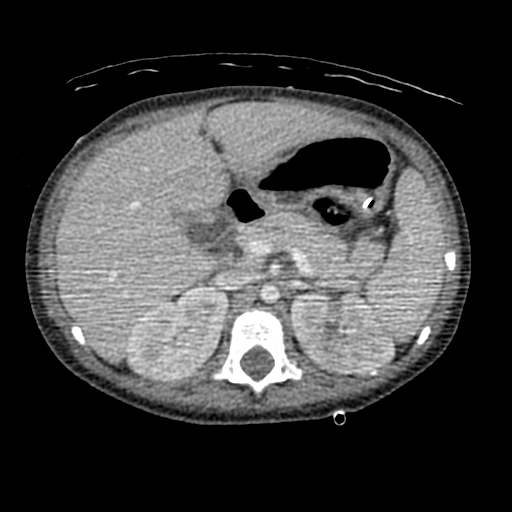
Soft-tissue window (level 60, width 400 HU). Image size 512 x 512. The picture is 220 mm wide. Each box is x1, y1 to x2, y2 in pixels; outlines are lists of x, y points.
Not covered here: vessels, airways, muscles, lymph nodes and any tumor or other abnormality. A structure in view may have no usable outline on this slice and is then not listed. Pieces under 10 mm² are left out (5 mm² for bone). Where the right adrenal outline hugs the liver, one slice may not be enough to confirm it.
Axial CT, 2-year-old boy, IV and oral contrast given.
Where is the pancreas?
Outline [285, 211, 299, 214, 317, 229, 336, 235, 348, 246, 359, 239, 381, 244, 384, 256, 380, 266, 363, 280, 355, 275, 340, 279, 322, 279, 314, 274, 298, 246, 278, 249, 267, 239, 249, 240, 246, 237, 244, 231, 249, 225].
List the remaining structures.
Spinal canal: outline [254, 347, 264, 348, 271, 355, 272, 358, 272, 366, 270, 371, 260, 378, 255, 378, 247, 375, 241, 366, 242, 357, 248, 350]
Liver: outline [242, 101, 278, 102, 328, 112, 370, 126, 376, 135, 349, 132, 319, 135, 247, 171, 225, 193, 220, 212, 213, 222, 195, 220, 185, 229, 186, 238, 210, 253, 218, 264, 217, 269, 146, 311, 127, 335, 122, 362, 115, 366, 105, 361, 93, 350, 84, 332, 65, 310, 58, 288, 55, 241, 74, 183, 92, 159, 140, 130, 182, 114]
Gallbladder: outline [220, 216, 223, 218, 224, 228, 220, 235, 214, 241, 210, 243, 196, 243, 189, 238, 187, 231, 193, 223, 213, 224]
Spleen: outline [408, 166, 422, 176, 435, 205, 443, 236, 444, 275, 437, 299, 426, 319, 409, 340, 401, 343, 385, 329, 368, 301, 367, 289, 372, 278, 383, 269, 399, 231, 393, 194]
Stomach: outline [331, 134, 378, 137, 392, 148, 395, 161, 391, 190, 376, 216, 369, 216, 355, 203, 333, 194, 315, 195, 299, 206, 277, 206, 259, 196, 247, 183, 246, 178, 252, 170, 288, 156, 305, 142]
Duodenum: outline [236, 186, 242, 186, 246, 188, 255, 196, 264, 206, 267, 211, 267, 214, 264, 217, 246, 225, 237, 223, 232, 218, 224, 204, 226, 194, 230, 189]
Small intestine: outline [326, 195, 345, 200, 359, 209, 362, 216, 360, 222, 355, 228, 344, 232, 332, 231, 321, 225, 304, 211, 303, 207, 309, 201, 318, 196]
Right kidney: outline [196, 286, 217, 289, 228, 301, 212, 353, 184, 379, 162, 381, 136, 374, 126, 360, 132, 330, 153, 308, 164, 302, 173, 304]
Left kidney: outline [309, 291, 331, 296, 353, 292, 368, 304, 394, 349, 393, 358, 377, 375, 364, 378, 330, 373, 305, 355, 294, 334, 291, 304, 297, 296]
Bones: x1=72 y1=326 x2=84 y2=343; outline [254, 310, 268, 312, 279, 321, 285, 356, 291, 364, 301, 371, 298, 379, 289, 377, 282, 381, 270, 382, 257, 391, 248, 383, 232, 382, 227, 378, 214, 377, 221, 371, 229, 355, 234, 322, 245, 312] with a hole [256, 344, 267, 349, 275, 361, 272, 370, 259, 382, 253, 381, 246, 375, 239, 364, 242, 355]; x1=418 y1=327 x2=429 y2=343; x1=445 y1=252 x2=455 y2=269
Skin surface: outline [229, 84, 296, 86, 342, 93, 378, 104, 407, 122, 430, 144, 455, 184, 465, 213, 471, 256, 469, 285, 459, 323, 449, 344, 430, 366, 367, 407, 335, 417, 283, 423, 199, 425, 175, 421, 120, 402, 81, 380, 56, 357, 38, 328, 26, 286, 26, 239, 37, 198, 59, 161, 86, 132, 133, 102, 164, 93]